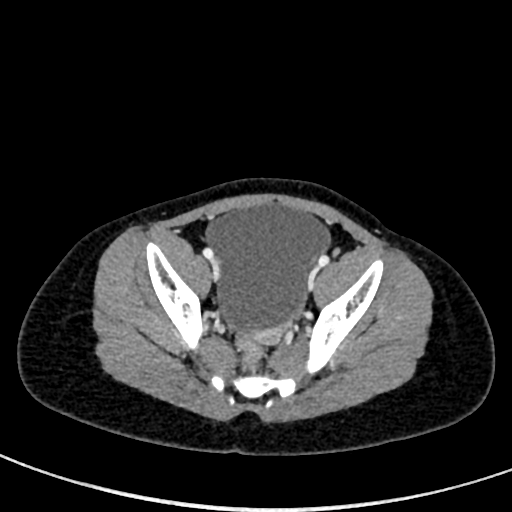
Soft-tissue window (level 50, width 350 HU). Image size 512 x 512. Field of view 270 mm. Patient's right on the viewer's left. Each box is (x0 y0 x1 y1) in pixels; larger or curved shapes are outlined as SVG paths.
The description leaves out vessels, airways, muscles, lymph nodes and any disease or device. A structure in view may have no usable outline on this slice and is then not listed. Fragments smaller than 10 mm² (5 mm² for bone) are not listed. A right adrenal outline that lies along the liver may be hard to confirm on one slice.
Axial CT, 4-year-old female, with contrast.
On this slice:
Bladder: outline M265 205L291 208L314 217L328 231L329 244L307 273L304 304L297 315L271 327L237 330L226 322L221 311L218 297L221 267L206 236V229L225 214Z. The large bowel is at outline M250 331L253 332L254 340L257 343L262 344L266 347L263 357L261 359H258L248 351H243L235 345V334L237 332Z. Rectum: (241 352 257 373). The uterus with cervix is at outline M277 327L281 329L282 337L276 344H266L258 342L256 340L255 333L257 331Z. Bone: outline M150 243L159 248L180 279L198 298L202 331L193 348L182 337L155 292L147 262L146 249Z; (212 377 223 390); outline M250 377L267 378L270 380L291 379L295 385L293 391L285 396H282L280 394V390L275 386L260 395L250 397L243 394L235 384L236 381Z; outline M377 260L382 263V273L372 300L329 359L320 368L311 372L308 369L310 341L321 311L345 293Z. Body surface (skin): outline M241 178H291L331 188L449 263L479 302L493 338V379L479 407L449 429L411 441L343 455L263 459L200 455L143 445L83 427L41 405L20 377L17 341L30 303L66 253L82 237L110 220Z.